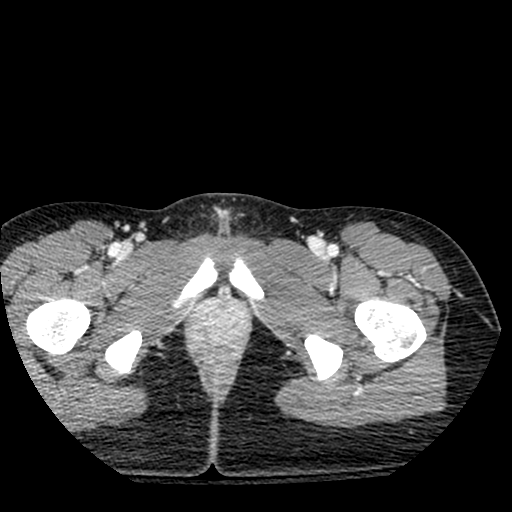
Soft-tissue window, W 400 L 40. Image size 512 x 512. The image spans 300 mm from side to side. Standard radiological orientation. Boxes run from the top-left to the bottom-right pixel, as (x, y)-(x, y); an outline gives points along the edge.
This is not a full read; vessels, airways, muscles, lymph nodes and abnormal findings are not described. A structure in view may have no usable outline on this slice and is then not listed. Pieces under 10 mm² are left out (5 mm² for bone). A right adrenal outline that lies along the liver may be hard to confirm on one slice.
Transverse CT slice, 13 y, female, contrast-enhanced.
Anatomy:
Right proximal femur at outline (61, 299) (76, 300) (83, 304) (89, 312) (90, 321) (87, 329) (76, 341) (72, 349) (60, 355) (40, 348) (29, 336) (26, 322) (29, 315) (37, 307) (47, 302); 9.2 cm². Left proximal femur: outline (364, 301) (398, 304) (411, 309) (425, 330) (425, 340) (411, 354) (397, 361) (387, 362) (379, 358) (374, 353) (375, 345) (362, 332) (354, 319) (356, 308); 10.7 cm². The other bones are at (105, 330)-(142, 373); outline (207, 257) (214, 263) (213, 267) (217, 273) (215, 280) (209, 286) (199, 292) (195, 297) (190, 297) (182, 302) (178, 307) (175, 307) (175, 301) (180, 296) (184, 286) (193, 277); outline (237, 258) (242, 260) (261, 288) (263, 296) (260, 299) (251, 299) (247, 294) (236, 287) (230, 281) (229, 275) (234, 267) (234, 263); (304, 334)-(342, 380). Skin surface: outline (203, 192) (252, 194) (302, 209) (373, 206) (400, 210) (439, 227) (469, 257) (493, 303) (499, 320) (499, 334) (485, 369) (467, 400) (445, 428) (406, 463) (387, 475) (341, 480) (269, 484) (141, 483) (117, 471) (85, 447) (43, 399) (20, 356) (6, 314) (0, 282) (3, 224) (21, 212) (56, 202) (107, 202) (158, 209).